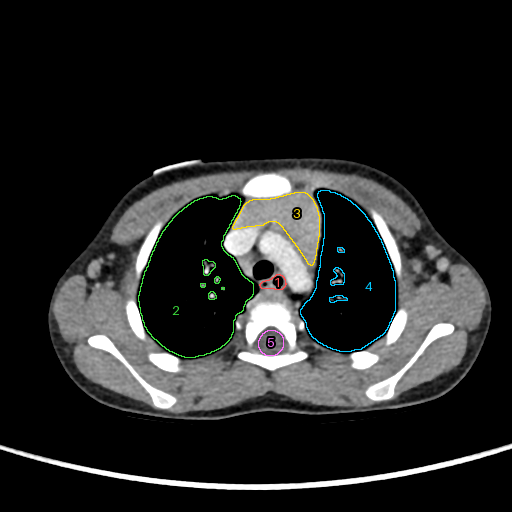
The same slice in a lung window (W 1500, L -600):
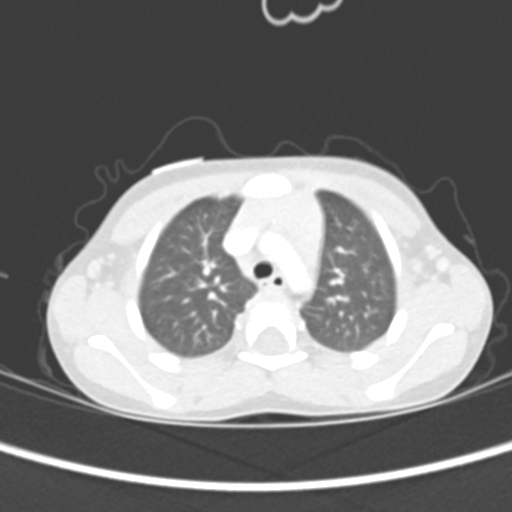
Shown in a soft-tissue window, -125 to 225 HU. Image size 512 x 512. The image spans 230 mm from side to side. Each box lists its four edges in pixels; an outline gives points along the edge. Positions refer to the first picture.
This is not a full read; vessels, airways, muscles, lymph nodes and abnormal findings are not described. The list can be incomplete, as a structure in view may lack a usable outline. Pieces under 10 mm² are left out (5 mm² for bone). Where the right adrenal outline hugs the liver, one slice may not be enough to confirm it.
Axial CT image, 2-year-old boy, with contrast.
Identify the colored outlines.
1: esophagus
2: right lung
3: thymus
4: left lung
5: vertebral canal
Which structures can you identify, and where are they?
Right lung at outline (231, 195) (241, 201) (221, 245) (233, 257) (241, 273) (253, 283) (253, 294) (235, 316) (233, 332) (224, 345) (204, 355) (184, 357) (162, 346) (144, 326) (138, 301) (144, 271) (162, 231) (179, 211) (199, 198) (212, 196) (221, 199) with a hole (205, 259) (215, 264) (207, 275) (203, 273) (202, 261). Thymus at outline (294, 192) (307, 193) (313, 199) (319, 215) (319, 236) (312, 265) (307, 263) (283, 228) (275, 221) (269, 221) (263, 225) (232, 228) (243, 205) (249, 200) (269, 199). Vertebral canal: outline (267, 330) (275, 330) (279, 332) (283, 337) (283, 347) (275, 355) (265, 355) (260, 351) (258, 347) (258, 340) (260, 336). The esophagus is at left=259, top=274, right=286, bottom=289. The left lung is at outline (320, 190) (340, 194) (365, 214) (381, 239) (393, 270) (395, 311) (391, 321) (382, 335) (361, 349) (339, 351) (323, 345) (311, 336) (300, 314) (300, 309) (316, 287) (320, 266) (324, 237) (324, 214) (317, 197) with a hole (336, 267) (344, 274) (344, 281) (332, 285) (330, 281) (337, 276) (333, 270). The bone is at outline (95, 335) (105, 336) (113, 344) (126, 362) (146, 383) (153, 388) (170, 395) (175, 399) (175, 401) (169, 407) (159, 407) (155, 405) (149, 392) (122, 361) (109, 351) (96, 348) (90, 345) (88, 340); left=126, top=301, right=144, bottom=338; left=136, top=225, right=159, bottom=271; left=149, top=353, right=178, bottom=371; outline (242, 352) (248, 352) (251, 354) (259, 354) (264, 356) (277, 356) (286, 354) (292, 355) (298, 352) (303, 352) (306, 356) (299, 361) (295, 361) (274, 369) (269, 369) (240, 358) (239, 354); outline (264, 175) (276, 175) (286, 179) (289, 183) (289, 190) (279, 195) (273, 196) (254, 196) (244, 193) (243, 190) (245, 186) (251, 180) (258, 176); outline (260, 304) (279, 304) (288, 312) (288, 320) (290, 323) (293, 324) (295, 330) (295, 343) (292, 347) (285, 335) (274, 325) (267, 325) (258, 333) (251, 343) (248, 341) (246, 338) (246, 326) (249, 322) (253, 320) (251, 318) (252, 311); left=352, top=351, right=378, bottom=369; outline (440, 323) (451, 324) (453, 326) (453, 330) (451, 333) (434, 339) (425, 347) (413, 363) (398, 379) (393, 388) (393, 394) (390, 397) (381, 399) (370, 398) (366, 394) (367, 390) (375, 384) (390, 378) (400, 371) (415, 355) (432, 328); outline (374, 214) (381, 218) (393, 239) (400, 261) (400, 267) (398, 272) (388, 251) (384, 239) (378, 229) (374, 219); left=387, top=310, right=406, bottom=343. Body surface (skin) at outline (300, 157) (350, 160) (388, 174) (414, 196) (442, 236) (476, 270) (489, 297) (489, 325) (477, 357) (460, 381) (436, 399) (406, 409) (337, 415) (256, 413) (194, 423) (143, 419) (108, 407) (85, 393) (68, 375) (54, 349) (49, 331) (49, 306) (60, 277) (123, 196) (153, 172) (179, 162).